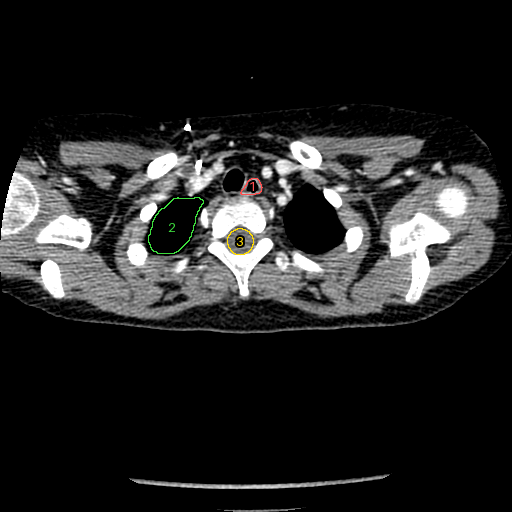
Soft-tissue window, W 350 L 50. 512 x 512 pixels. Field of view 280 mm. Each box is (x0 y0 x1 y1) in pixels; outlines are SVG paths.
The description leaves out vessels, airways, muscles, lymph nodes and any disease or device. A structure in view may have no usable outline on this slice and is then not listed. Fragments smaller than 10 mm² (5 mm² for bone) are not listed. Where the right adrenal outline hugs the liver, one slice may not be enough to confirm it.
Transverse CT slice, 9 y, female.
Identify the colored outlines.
1: esophagus
2: right lung
3: spinal canal
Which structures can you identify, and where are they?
- Spinal canal: (227 228 253 254)
- Right lung: (148 197 203 253)
- Left lung: outline M306 185L316 190L331 207L337 223L343 231L338 243L322 251L301 249L290 238L284 222V215L288 206Z
- Esophagus: (240 178 262 194)
- Bones: (2 173 38 236); (37 215 91 248); (41 260 64 297); (127 243 146 265); (140 203 156 221); (147 153 177 178); (176 260 186 271); (201 209 207 226); outline M263 238H268L271 241L272 246L250 270L247 277L248 292L246 295H242L235 274L215 254L212 253L208 249V247L213 242L217 241L223 244L232 254H248Z; (212 201 265 239); (277 258 287 269); (291 141 321 168); (294 253 321 271); (324 189 342 207); (346 227 362 251); outline M417 213L424 214L432 219L443 227L449 233V236L445 241L431 243L425 247L424 253L427 257L430 271L419 297L408 301L406 300V294L411 284V262L416 256V252L412 251L393 256L390 251V232L393 227L411 220Z; (438 188 466 216)
- Skin surface: outline M339 103L379 104L431 112L449 116L468 126L489 152L510 213V260L444 310L412 323L383 327L269 333L150 329L57 317L27 305L1 289V209L26 143L44 119L62 114L109 112L172 120Z